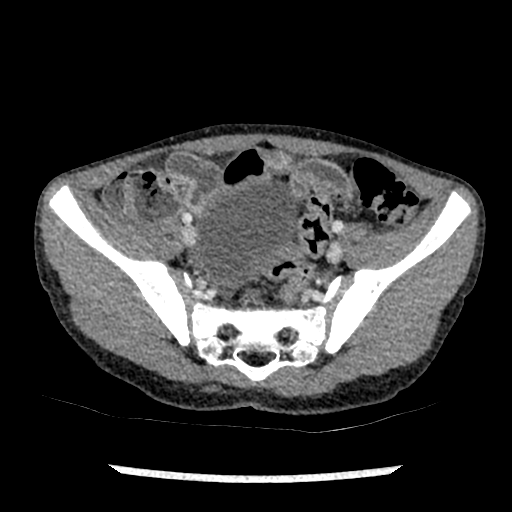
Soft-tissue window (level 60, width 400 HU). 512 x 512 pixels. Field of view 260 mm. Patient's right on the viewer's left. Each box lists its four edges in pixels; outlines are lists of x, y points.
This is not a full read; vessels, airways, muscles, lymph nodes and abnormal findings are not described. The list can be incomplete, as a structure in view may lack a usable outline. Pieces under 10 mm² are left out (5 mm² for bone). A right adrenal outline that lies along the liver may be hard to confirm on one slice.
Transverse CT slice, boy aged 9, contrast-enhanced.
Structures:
The large bowel is at outline (124, 169) (157, 171) (161, 175) (162, 182) (178, 194) (182, 203) (181, 211) (171, 219) (141, 227) (129, 226) (119, 221) (104, 205) (101, 191) (112, 176); outline (316, 186) (328, 187) (338, 192) (342, 198) (333, 204) (331, 236) (327, 246) (320, 256) (308, 258) (315, 266) (315, 273) (295, 302) (290, 304) (284, 302) (279, 295) (287, 280) (267, 277) (260, 269) (268, 259) (288, 245) (298, 243) (298, 219) (306, 212) (308, 198); outline (365, 155) (381, 161) (403, 178) (417, 194) (419, 206) (414, 215) (405, 223) (398, 226) (384, 223) (370, 209) (359, 203) (358, 196) (343, 165) (352, 158). Small bowel: outline (248, 146) (280, 150) (297, 160) (317, 158) (332, 162) (345, 175) (352, 195) (346, 200) (338, 190) (319, 183) (298, 199) (290, 186) (290, 176) (281, 173) (224, 188) (195, 214) (184, 202) (189, 187) (185, 183) (167, 184) (164, 181) (165, 162) (173, 152) (187, 152) (223, 166). Bladder at outline (269, 179) (281, 181) (296, 203) (288, 240) (245, 281) (235, 284) (218, 281) (204, 272) (196, 259) (200, 216) (221, 193). Rectum at left=244, top=288, right=262, bottom=300. Bone at outline (63, 186) (68, 187) (86, 219) (115, 250) (133, 260) (157, 261) (166, 267) (184, 301) (189, 331) (189, 342) (186, 345) (182, 345) (169, 330) (141, 294) (135, 282) (118, 265) (82, 239) (49, 205) (51, 198); left=184, top=273, right=191, bottom=287; outline (197, 303) (229, 311) (251, 312) (312, 310) (320, 306) (325, 309) (324, 338) (316, 346) (312, 361) (300, 366) (285, 365) (263, 379) (253, 380) (234, 365) (214, 365) (200, 355) (192, 333) (191, 317) with a hole (226, 322) (242, 332) (229, 345) (214, 336) (217, 327) with a hole (285, 326) (299, 332) (299, 339) (291, 346) (280, 346) (273, 337) with a hole (241, 349) (271, 350) (276, 357) (265, 366) (252, 367) (236, 355); left=322, top=276, right=341, bottom=302; outline (454, 191) (467, 202) (469, 213) (439, 247) (387, 285) (372, 308) (336, 351) (333, 353) (327, 351) (325, 344) (329, 337) (333, 313) (344, 294) (343, 291) (354, 282) (355, 273) (360, 269) (377, 270) (390, 267) (412, 252) (431, 229). Body surface (skin) at outline (230, 123) (298, 125) (344, 134) (452, 174) (465, 181) (478, 195) (485, 218) (485, 240) (475, 283) (433, 361) (413, 384) (395, 397) (355, 411) (317, 417) (289, 417) (252, 409) (219, 412) (173, 409) (102, 370) (82, 352) (61, 325) (40, 281) (34, 255) (36, 207) (47, 184) (78, 166) (183, 132).